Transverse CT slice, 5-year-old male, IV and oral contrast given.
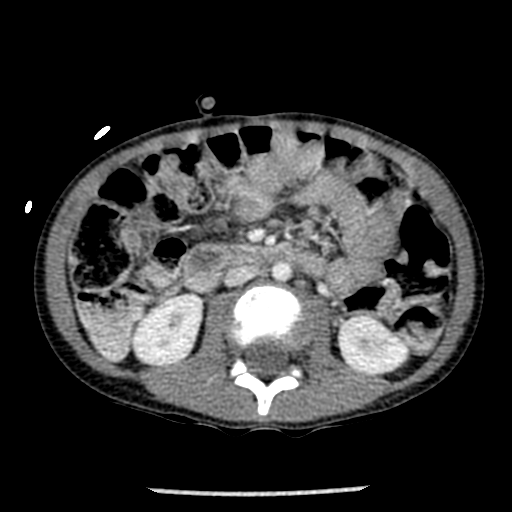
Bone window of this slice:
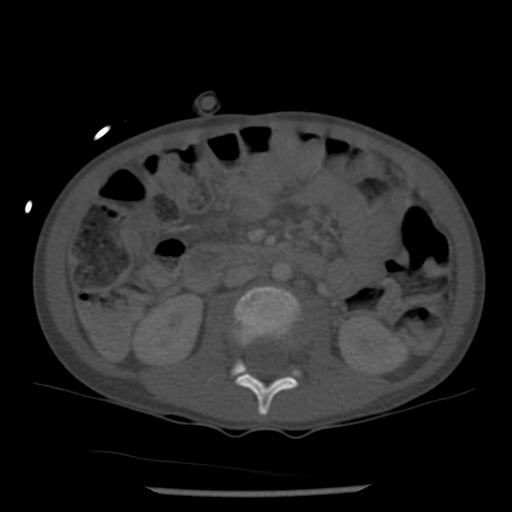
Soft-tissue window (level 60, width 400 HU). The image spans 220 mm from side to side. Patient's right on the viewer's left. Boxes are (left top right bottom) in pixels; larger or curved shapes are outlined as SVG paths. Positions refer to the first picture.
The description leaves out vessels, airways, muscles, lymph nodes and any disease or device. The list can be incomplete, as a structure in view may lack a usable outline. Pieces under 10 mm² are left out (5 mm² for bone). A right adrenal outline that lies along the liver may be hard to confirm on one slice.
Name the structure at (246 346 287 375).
Vertebral canal.
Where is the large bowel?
Outline M253 123L266 124L275 130L273 151L254 157L242 172L220 176L213 185L214 203L204 215L190 216L178 224L162 225L144 240L175 235L189 239V246L182 257V286L144 313L133 327L128 350L119 361L103 359L80 323L67 265L70 240L92 194L113 168L136 156Z; outline M293 129L329 130L389 156L411 176L431 203L451 237L456 262L449 321L431 355H413L400 336L373 313H344L342 296L379 280L384 274L383 260L400 249L395 213L385 200L377 201L369 208L349 177L322 166L323 146L313 142L301 145Z; area 67.9 cm².
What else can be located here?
- Right kidney: outline M186 294L197 296L202 302L189 352L181 360L171 365H155L143 361L134 348L133 336L136 328L156 308L176 296Z; area 6.6 cm²
- Duodenum: outline M199 244H210L227 248L235 253L261 254L266 257L285 252H306L320 257L327 267V272L323 278H316L299 265L285 259L231 263L224 267L223 273L209 291L201 292L188 287L185 283L186 260L192 249Z; area 5.2 cm²
- Small bowel: outline M277 121L290 122L291 134L300 148L320 146L319 166L346 179L368 211H373L380 204L389 207L397 246L380 256L381 274L377 278L340 294L327 285L329 264L346 254L338 214L328 204L282 202L258 219L240 221L233 219L218 203L217 185L222 180L230 176H244L256 160L274 155L278 139Z; area 20.4 cm²
- Left kidney: outline M353 316L371 317L385 326L407 347L408 352L405 359L387 371L374 374L362 373L350 366L342 355L339 334L343 324Z; area 5.5 cm²
- Bone: outline M238 361H240L245 366L246 371L249 374L259 380L266 387L278 378L291 376L294 370H297L299 372V375L292 376L295 378L298 384L291 389H283L276 393L271 400L267 413L262 415L258 412V399L256 395L249 388L235 383L237 376L232 375L231 372L234 365Z; outline M268 285L284 289L295 297L300 308L298 318L292 323L287 332L279 337L266 334L257 336L248 343H240L233 331L241 327L239 321L235 322L234 308L238 300L248 290Z
- Body surface (skin): outline M282 113L329 116L381 132L423 154L450 181L475 228L484 270L481 312L460 360L439 383L399 406L313 430L216 428L179 417L132 409L85 385L67 369L50 346L40 324L34 296L33 272L39 237L62 191L84 167L108 149L161 126L185 118L224 119L233 115L259 119Z